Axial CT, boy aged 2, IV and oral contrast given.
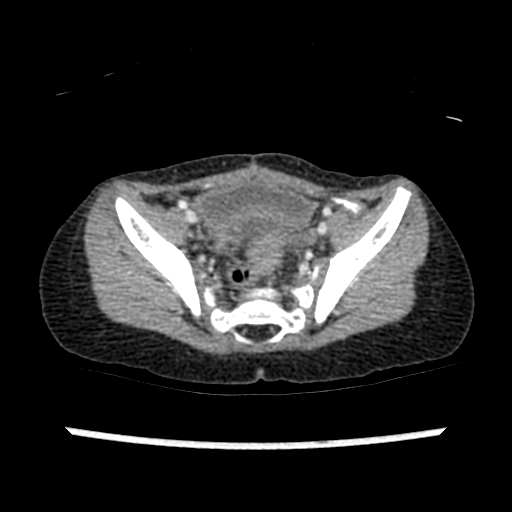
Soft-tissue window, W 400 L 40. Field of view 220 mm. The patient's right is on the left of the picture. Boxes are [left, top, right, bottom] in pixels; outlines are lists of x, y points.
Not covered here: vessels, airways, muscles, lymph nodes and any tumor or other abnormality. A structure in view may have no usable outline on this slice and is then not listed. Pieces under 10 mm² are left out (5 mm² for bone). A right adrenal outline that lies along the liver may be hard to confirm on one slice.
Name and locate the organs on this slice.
| Structure | Location |
|---|---|
| Large intestine | [246, 234, 284, 268]; [329, 196, 365, 215] |
| Urinary bladder | outline 250,182 264,184 307,200 313,207 310,217 304,222 294,223 270,212 256,212 244,213 224,222 215,222 203,218 198,213 195,202 201,194 |
| Rectum | [225, 262, 273, 290] |
| Skeleton | outline 118,198 125,200 156,232 184,255 190,265 199,299 200,312 198,315 192,312 177,292 176,287 131,242 116,211 115,203; [204, 288, 214, 306]; outline 257,299 272,302 287,313 291,313 298,308 301,309 305,319 303,326 296,332 285,333 278,341 270,341 281,331 282,327 279,324 269,322 242,323 236,325 233,329 239,336 242,336 252,343 241,344 232,333 229,331 220,331 212,324 211,315 215,309 229,313 242,304; [253, 289, 272, 297]; [293, 285, 313, 307]; outline 399,187 408,191 410,195 395,231 382,248 356,274 356,279 352,280 343,291 325,318 318,322 314,314 317,298 331,258 357,242 376,223 391,203 |
| Outer skin contour | outline 230,153 288,154 349,174 399,176 419,187 455,237 471,276 473,314 458,347 435,361 349,380 244,386 211,386 170,380 137,369 90,361 65,349 48,328 39,297 42,261 50,241 65,219 95,187 114,176 |